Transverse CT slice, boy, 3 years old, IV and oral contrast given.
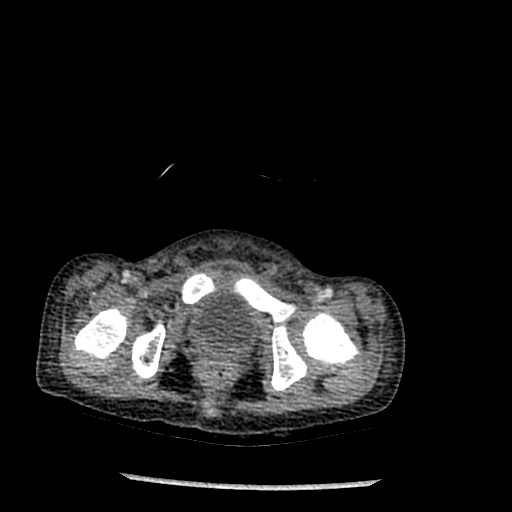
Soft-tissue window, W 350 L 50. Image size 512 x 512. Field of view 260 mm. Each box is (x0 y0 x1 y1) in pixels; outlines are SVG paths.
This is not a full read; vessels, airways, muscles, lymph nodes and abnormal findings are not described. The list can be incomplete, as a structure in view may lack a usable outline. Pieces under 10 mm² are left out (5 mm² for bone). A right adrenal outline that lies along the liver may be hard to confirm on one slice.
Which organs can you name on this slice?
Upper right femur, bladder, rectum and upper left femur.
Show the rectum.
At (196 360 238 392).
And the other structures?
Upper right femur: (75 308 126 357)
Bladder: outline M213 293L234 294L252 311L257 324V336L248 354L234 359H218L200 350L192 342L188 332L192 314L200 301Z
Upper left femur: (303 314 356 363)
Remaining bones: (132 325 165 378); (183 274 213 303); outline M242 279L251 280L273 298L286 305L292 306V312L283 320L276 321L274 320L273 315L269 311H262L254 307L236 287V283Z; (271 326 306 390)
Body surface (skin): outline M210 229H230L260 236L285 248L317 272L332 276H360L380 285L397 306L405 336L403 370L390 402L372 415L319 431L268 439H225L101 413L56 397L40 386L36 376V357L44 303L52 281L66 263L89 253L140 258L185 236Z